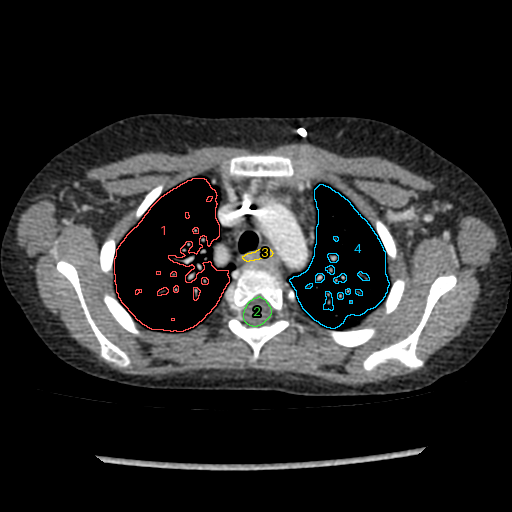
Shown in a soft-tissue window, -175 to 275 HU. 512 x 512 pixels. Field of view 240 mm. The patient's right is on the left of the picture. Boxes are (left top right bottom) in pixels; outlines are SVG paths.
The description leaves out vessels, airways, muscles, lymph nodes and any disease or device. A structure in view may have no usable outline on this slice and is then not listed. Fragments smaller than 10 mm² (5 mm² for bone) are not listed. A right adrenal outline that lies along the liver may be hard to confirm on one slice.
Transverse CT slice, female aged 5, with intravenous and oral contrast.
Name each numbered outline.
1: right lung
2: spinal canal
3: esophagus
4: left lung
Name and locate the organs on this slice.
Spinal canal: (243 296 271 326)
Right lung: outline M192 178L206 179L216 192L215 217L219 236L209 246L206 237L201 236L199 243L202 247L196 254L188 252L192 243L187 241L180 249L184 256L168 257L174 262L194 266L185 276L187 282L193 280L204 268L202 263L208 261L217 270H228L229 282L216 305L193 327L183 331L151 329L137 320L118 297L114 281L116 249L161 196Z
Left lung: outline M319 184L330 187L347 199L370 225L385 251V273L389 282L385 296L375 307L360 315H348L335 328L320 324L302 308L289 281L308 268L314 255L318 223L314 189Z with a hole M326 291L331 294V310L323 308Z
Esophagus: (242 247 273 261)
Skeleton: outline M60 261H64L74 267L77 272L81 293L89 316L103 336L125 354L129 361L126 365L109 360L102 355L101 344L86 317L75 288L71 282L57 269V264Z; (100 241 115 271); outline M107 297L114 299L125 310L136 331L135 333L128 331L124 328L113 316L105 302V299Z; (136 187 161 215); outline M232 319H236L247 329L261 328L265 326L269 327L281 321H285L288 324L280 332L265 341L260 347L257 356L255 357L254 349L252 346L231 330L229 322Z; (230 156 293 176); (234 268 282 310); (335 329 372 347); outline M450 275L456 279L454 287L438 298L418 336L414 351L415 356L421 362V365L410 367L399 358L389 357L377 363L371 369H366L364 367V362L373 353L403 341L415 331L424 314L432 284L439 277Z; (376 224 396 256); (386 281 404 312)
Outer skin contour: outline M155 113L201 117L349 116L383 122L418 139L469 175L488 196L510 230V301L497 327L475 356L458 370L425 387L386 395L324 398L251 390L153 389L102 379L66 363L42 341L1 283V231L28 184L56 155L109 124Z